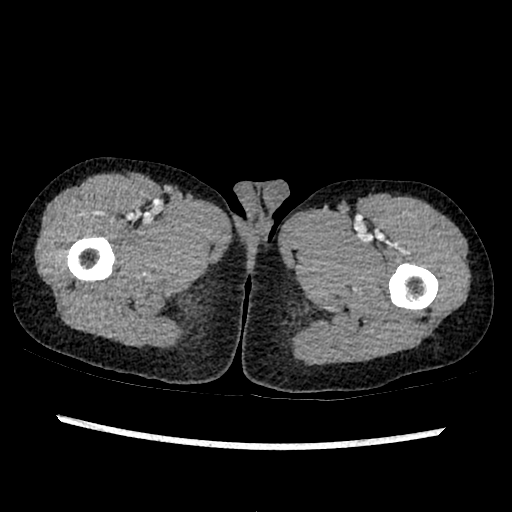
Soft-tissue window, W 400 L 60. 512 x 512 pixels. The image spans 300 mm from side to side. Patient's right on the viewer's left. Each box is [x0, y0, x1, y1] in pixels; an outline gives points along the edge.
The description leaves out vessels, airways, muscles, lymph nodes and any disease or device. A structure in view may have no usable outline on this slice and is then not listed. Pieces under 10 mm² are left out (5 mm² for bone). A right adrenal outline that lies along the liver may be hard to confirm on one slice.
Pediatric CT, axial slice, male, 10 years old, with intravenous contrast.
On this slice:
| Organ or tissue | Where |
|---|---|
| Gonads (testes) | outline 244,181 250,183 255,190 258,204 258,213 255,216 250,215 245,210 234,189 237,183; outline 275,179 280,179 285,182 289,192 287,196 274,209 269,210 266,207 263,200 262,186 266,182 |
| Bones | outline 85,237 102,237 107,240 112,249 114,254 112,270 111,273 103,279 79,279 67,266 67,253 69,249 78,240; outline 403,263 425,268 432,273 438,281 436,296 424,308 410,309 400,307 391,300 389,280 398,266 |
| Skin surface | outline 99,157 172,166 227,197 234,193 232,186 239,180 263,181 279,177 289,185 291,193 287,199 290,204 325,186 346,180 406,180 431,186 462,211 483,244 493,278 493,307 489,324 475,346 454,363 409,375 375,389 347,393 289,394 274,391 253,382 238,367 232,367 206,383 172,385 99,369 56,353 33,339 16,314 12,288 14,239 29,206 51,181 70,167 |